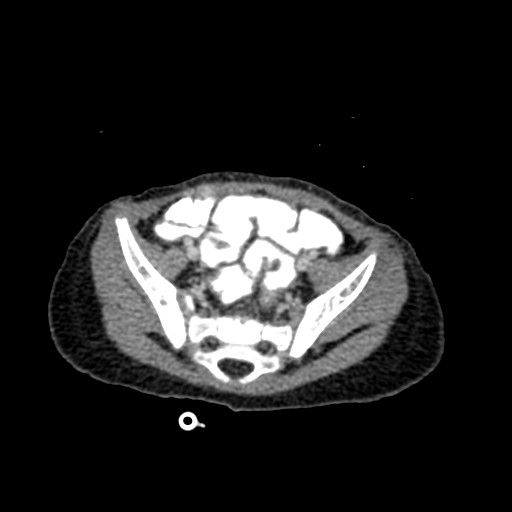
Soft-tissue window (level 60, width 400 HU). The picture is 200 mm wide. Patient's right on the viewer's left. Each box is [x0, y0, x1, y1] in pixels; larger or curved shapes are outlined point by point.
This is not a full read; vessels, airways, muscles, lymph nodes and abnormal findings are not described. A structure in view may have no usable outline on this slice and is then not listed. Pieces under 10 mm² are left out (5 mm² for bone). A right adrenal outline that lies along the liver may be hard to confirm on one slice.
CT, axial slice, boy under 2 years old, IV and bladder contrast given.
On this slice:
The large bowel is at outline 232,193 260,194 293,206 311,208 330,218 343,234 341,251 335,256 328,256 319,248 299,254 295,263 297,279 268,313 262,311 252,295 226,307 219,301 210,289 199,262 200,235 197,238 184,236 169,243 154,233 153,225 157,218 189,228 202,226 205,231 219,200. Small bowel: [161, 195, 217, 226]. The bone is at outline 117,218 127,220 129,229 144,256 176,290 176,301 184,318 183,324 185,327 185,340 178,348 166,335 151,300 126,263 118,235; [186, 296, 192, 308]; outline 192,316 214,319 218,317 239,318 242,324 247,320 255,320 264,326 289,326 292,333 291,339 284,350 279,350 273,342 266,339 260,339 254,343 251,348 264,357 276,356 279,366 273,371 262,373 244,383 240,380 254,370 254,364 245,359 222,357 216,365 228,378 224,381 216,377 194,355 198,351 205,354 214,352 227,344 215,335 207,335 198,342 193,342 188,335; outline 371,254 375,255 375,263 361,291 322,330 299,357 291,356 289,353 298,326 306,312 306,307 349,275. The body surface (skin) is at outline 222,170 274,174 313,183 399,233 424,266 443,311 445,342 432,371 410,387 376,401 279,410 239,410 113,385 84,374 66,361 50,336 48,305 57,270 81,226 100,207 120,197.